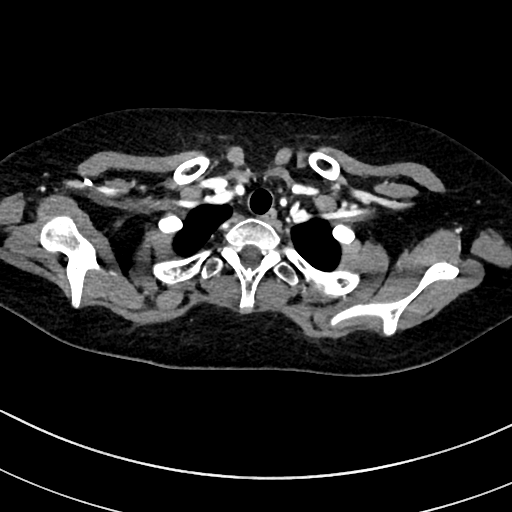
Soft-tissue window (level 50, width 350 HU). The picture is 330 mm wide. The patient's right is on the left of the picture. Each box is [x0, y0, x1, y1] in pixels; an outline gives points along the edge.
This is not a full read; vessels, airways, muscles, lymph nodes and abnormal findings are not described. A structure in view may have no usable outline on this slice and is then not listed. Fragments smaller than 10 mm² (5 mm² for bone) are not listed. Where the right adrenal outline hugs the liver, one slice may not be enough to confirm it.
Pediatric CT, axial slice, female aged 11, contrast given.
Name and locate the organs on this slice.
[{"structure": "spinal canal", "location": ["[241, 245, 260, 265]"]},
{"structure": "right lung", "location": ["outline 199,206 227,206 231,212 229,216 224,219 196,249 187,254 181,253 176,249 175,246 176,238 183,229 189,214"]},
{"structure": "left lung", "location": ["[292, 218, 340, 271]"]},
{"structure": "esophagus", "location": ["[257, 208, 276, 219]"]},
{"structure": "bones", "location": ["outline 64,216 73,222 78,233 92,246 98,266 97,269 90,268 85,272 80,300 77,306 72,302 71,287 67,277 68,256 59,250 51,251 46,249 40,240 45,225 55,218", "outline 206,251 209,253 201,262 198,270 186,279 175,281 173,283 168,283 160,279 154,273 154,267 157,264 183,260", "[158, 216, 182, 232]", "[174, 156, 208, 184]", "[202, 256, 222, 279]", "outline 249,219 264,222 273,229 279,238 279,241 272,249 279,254 278,263 286,262 291,266 297,275 297,280 295,284 289,284 279,279 274,269 270,267 263,273 257,283 252,305 241,307 242,289 240,279 235,269 222,255 222,252 225,247 232,249 237,247 229,242 226,236 237,224 with a hole 246,243 256,245 264,255 261,263 253,271 249,268 245,269 239,262 237,252", "outline 287,249 294,250 310,266 316,270 324,273 345,271 351,274 355,274 358,278 358,281 356,285 347,293 340,295 327,293 323,284 317,283 312,278 308,279 305,274 288,258 285,252", "[309, 152, 339, 180]", "[332, 225, 354, 243]", "outline 440,262 445,262 457,268 457,274 451,279 435,280 424,287 402,310 393,332 386,333 384,331 383,318 375,314 353,315 341,319 334,324 332,323 332,320 336,315 354,306 393,303 407,297 417,288 428,269 434,264"]},
{"structure": "skin surface", "location": ["outline 146,107 257,110 320,116 388,116 423,124 453,138 511,181 510,320 421,367 385,375 346,377 301,371 160,367 68,345 2,309 1,158 87,118 116,110"]}]